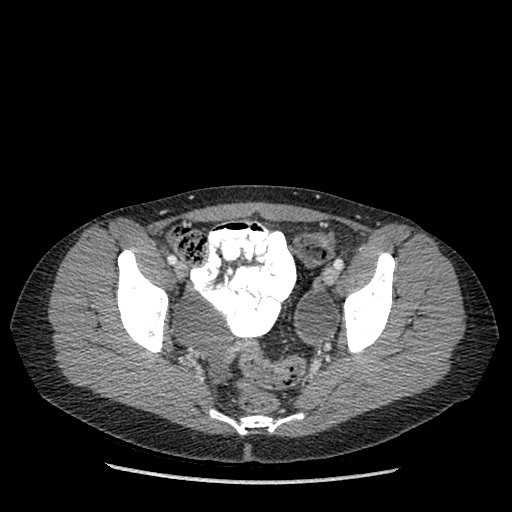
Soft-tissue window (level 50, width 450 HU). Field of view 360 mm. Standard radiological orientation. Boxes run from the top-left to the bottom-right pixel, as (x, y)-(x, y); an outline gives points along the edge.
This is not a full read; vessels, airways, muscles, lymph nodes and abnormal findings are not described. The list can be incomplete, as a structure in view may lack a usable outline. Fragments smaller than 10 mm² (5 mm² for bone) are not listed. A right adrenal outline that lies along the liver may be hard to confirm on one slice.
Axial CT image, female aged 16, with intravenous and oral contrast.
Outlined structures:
| Organ or tissue | Where |
|---|---|
| Large intestine | outline (180, 223) (186, 223) (196, 227) (203, 232) (207, 238) (207, 257) (204, 263) (200, 266) (187, 265) (178, 257) (166, 240) (166, 232) (173, 226); outline (245, 339) (255, 340) (271, 360) (289, 353) (300, 355) (306, 365) (305, 373) (301, 380) (292, 387) (281, 390) (269, 389) (248, 380) (244, 376) (238, 361) (231, 364) (224, 361) (226, 350) (232, 344); outline (310, 231) (323, 232) (335, 238) (336, 250) (333, 257) (327, 263) (317, 267) (307, 268) (292, 252) (288, 244) (288, 239) (295, 234); about 26.4 cm² on this slice |
| Gonads (ovaries) | outline (189, 292) (194, 292) (209, 302) (221, 314) (229, 328) (230, 340) (223, 351) (218, 354) (203, 354) (189, 349) (182, 345) (174, 335) (172, 329) (174, 310) (181, 297); outline (315, 287) (323, 288) (332, 298) (337, 309) (338, 322) (334, 332) (327, 340) (318, 344) (309, 344) (299, 337) (295, 328) (294, 317) (300, 299) (306, 292); about 23.2 cm² on this slice |
| Small intestine | outline (242, 220) (256, 221) (280, 231) (295, 271) (293, 285) (280, 303) (274, 323) (265, 333) (252, 337) (236, 335) (222, 311) (194, 288) (190, 276) (191, 270) (208, 263) (210, 231) (220, 224); about 41.9 cm² on this slice |
| Rectum | outline (239, 378) (249, 382) (262, 390) (272, 392) (279, 401) (279, 406) (277, 409) (268, 413) (250, 413) (244, 410) (239, 404) (239, 395) (235, 386) (235, 383); about 5.2 cm² on this slice |
| Skeleton | outline (130, 249) (133, 250) (142, 275) (162, 289) (167, 296) (162, 344) (160, 350) (154, 353) (130, 338) (118, 309) (118, 257) (122, 252); outline (211, 409) (232, 419) (238, 425) (242, 423) (240, 419) (241, 418) (254, 415) (263, 415) (270, 417) (273, 423) (275, 423) (279, 419) (286, 418) (295, 414) (302, 413) (304, 415) (301, 419) (291, 419) (287, 422) (280, 424) (272, 432) (268, 430) (268, 426) (245, 427) (244, 429) (247, 432) (245, 434) (241, 434) (231, 424) (220, 419) (211, 417) (209, 412); outline (383, 252) (389, 254) (395, 262) (391, 285) (391, 307) (381, 334) (374, 342) (355, 353) (348, 347) (344, 303) (353, 291) (361, 289) (371, 280) (378, 257) |
| Outer skin contour | outline (236, 184) (291, 186) (333, 194) (407, 218) (452, 248) (479, 280) (497, 326) (493, 349) (471, 392) (435, 418) (379, 445) (327, 459) (279, 464) (221, 463) (165, 455) (103, 433) (50, 403) (32, 379) (12, 332) (16, 302) (40, 259) (65, 236) (113, 210) (191, 190) |